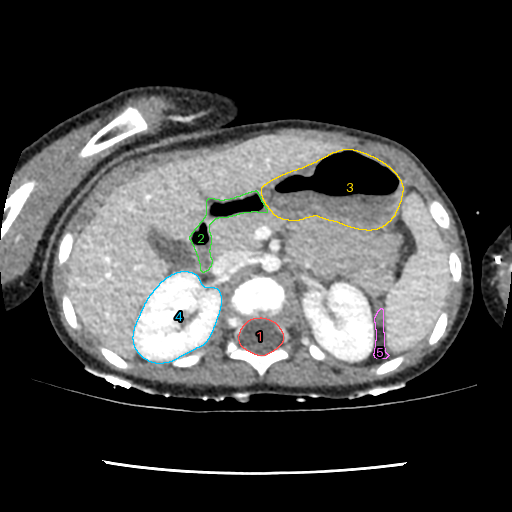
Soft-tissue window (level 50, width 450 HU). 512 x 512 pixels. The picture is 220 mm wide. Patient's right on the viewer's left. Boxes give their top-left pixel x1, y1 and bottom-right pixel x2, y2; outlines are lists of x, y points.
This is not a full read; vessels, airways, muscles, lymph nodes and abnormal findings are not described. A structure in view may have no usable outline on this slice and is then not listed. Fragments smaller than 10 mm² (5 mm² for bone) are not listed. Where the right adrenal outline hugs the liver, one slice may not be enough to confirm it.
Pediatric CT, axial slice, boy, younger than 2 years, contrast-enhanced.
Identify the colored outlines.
1: spinal canal
2: duodenum
3: stomach
4: right kidney
5: large intestine
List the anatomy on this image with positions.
The liver is at outline [276, 133, 314, 138, 341, 147, 280, 173, 249, 191, 227, 198, 207, 197, 205, 213, 185, 236, 146, 228, 144, 233, 148, 245, 169, 270, 137, 312, 131, 331, 134, 356, 124, 358, 101, 345, 73, 307, 68, 290, 68, 268, 79, 234, 104, 201, 121, 185, 148, 170, 213, 154, 257, 136]; about 36.8 cm² on this slice. The right kidney is at outline [180, 271, 192, 272, 205, 287, 219, 290, 219, 314, 203, 345, 169, 362, 148, 361, 134, 347, 134, 326, 153, 290, 166, 277]; about 10.8 cm² on this slice. The gallbladder is at outline [147, 229, 154, 229, 172, 236, 186, 238, 193, 249, 199, 270, 192, 271, 181, 269, 172, 272, 169, 266, 149, 244, 146, 237]; about 2.6 cm² on this slice. Duodenum at outline [255, 190, 258, 192, 267, 212, 252, 211, 216, 218, 209, 225, 211, 235, 209, 251, 212, 263, 208, 270, 202, 272, 189, 236, 206, 214, 206, 200, 208, 198, 220, 200, 229, 199]; about 3.7 cm² on this slice. Pancreas at outline [252, 213, 272, 216, 299, 236, 311, 240, 334, 264, 353, 268, 388, 268, 393, 275, 392, 285, 380, 296, 375, 297, 340, 274, 333, 279, 319, 279, 290, 257, 282, 236, 276, 229, 263, 224, 251, 231, 251, 236, 259, 242, 260, 247, 233, 247, 213, 257, 210, 228, 212, 224, 217, 220]; about 8.2 cm² on this slice. Spinal canal at x1=238 y1=317 x2=283 y2=355. Stomach at outline [342, 149, 373, 156, 397, 174, 403, 191, 390, 221, 377, 229, 366, 230, 316, 215, 288, 220, 272, 213, 261, 195, 264, 184]; about 15.0 cm² on this slice. Small intestine at outline [311, 217, 361, 231, 380, 230, 391, 222, 396, 222, 406, 236, 406, 241, 401, 248, 399, 268, 394, 271, 387, 266, 350, 266, 332, 261, 311, 238, 297, 233, 285, 223, 286, 221, 298, 222]; about 7.0 cm² on this slice. Left kidney at outline [337, 282, 346, 282, 358, 287, 369, 304, 373, 325, 373, 346, 371, 352, 360, 361, 346, 361, 327, 351, 315, 338, 302, 307, 301, 300, 305, 291, 313, 289, 326, 296, 331, 286]; about 7.9 cm² on this slice. Large intestine: x1=373 y1=308 x2=389 y2=358. Spleen at outline [412, 191, 425, 204, 443, 240, 448, 256, 449, 279, 443, 305, 428, 334, 409, 349, 389, 352, 385, 339, 385, 296, 400, 279, 408, 258, 418, 250, 416, 238, 401, 215, 402, 202]; about 11.7 cm² on this slice. The skeleton is at outline [29, 182, 33, 185, 30, 193, 9, 228, 5, 232, 3, 232, 2, 226, 8, 214, 6, 203, 9, 197, 23, 184]; x1=59 y1=235 x2=72 y2=261; x1=63 y1=298 x2=76 y2=326; outline [130, 108, 135, 109, 141, 115, 146, 124, 144, 129, 133, 133, 96, 153, 87, 156, 82, 155, 82, 150, 86, 144, 101, 129]; x1=103 y1=350 x2=125 y2=367; x1=176 y1=355 x2=198 y2=366; outline [230, 344, 235, 345, 239, 349, 246, 350, 261, 356, 280, 349, 286, 353, 286, 356, 283, 359, 272, 363, 261, 373, 248, 362, 242, 359, 236, 359, 232, 357, 228, 352, 228, 346]; x1=230 y1=319 x2=237 y2=325; x1=232 y1=277 x2=284 y2=314; x1=310 y1=346 x2=323 y2=359; x1=378 y1=358 x2=401 y2=373; x1=430 y1=202 x2=449 y2=227; x1=430 y1=314 x2=447 y2=342; x1=449 y1=254 x2=461 y2=280. Outer skin contour: outline [154, 84, 214, 92, 226, 98, 244, 119, 253, 122, 313, 120, 382, 136, 403, 146, 443, 189, 469, 242, 476, 249, 482, 250, 510, 234, 511, 282, 507, 299, 510, 303, 497, 311, 475, 309, 447, 350, 408, 383, 379, 385, 349, 397, 264, 392, 172, 399, 152, 395, 115, 375, 92, 373, 62, 342, 38, 301, 1, 298, 4, 293, 0, 282, 1, 203, 20, 159, 35, 140, 67, 118, 119, 92].